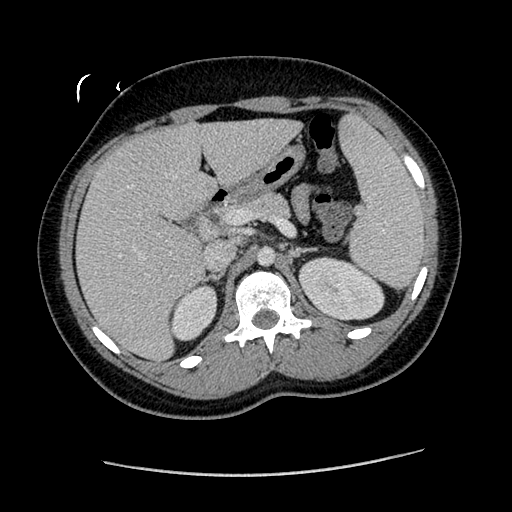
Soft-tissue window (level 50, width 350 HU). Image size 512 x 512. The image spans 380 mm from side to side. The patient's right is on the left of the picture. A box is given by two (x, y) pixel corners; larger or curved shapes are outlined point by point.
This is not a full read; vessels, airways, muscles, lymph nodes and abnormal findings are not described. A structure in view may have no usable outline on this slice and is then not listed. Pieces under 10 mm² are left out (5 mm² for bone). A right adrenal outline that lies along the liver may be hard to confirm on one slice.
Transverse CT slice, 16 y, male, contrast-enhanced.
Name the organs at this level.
Liver, right kidney, gallbladder, duodenum, stomach, pancreas, vertebral canal, small bowel, left kidney, large bowel and spleen.
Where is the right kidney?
Outline (200, 286) (209, 288) (214, 294) (215, 310) (213, 316) (195, 337) (191, 339) (180, 339) (175, 335) (172, 328) (174, 309) (183, 297).
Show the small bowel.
Outline (306, 182) (312, 183) (314, 185) (314, 189) (309, 193) (309, 219) (306, 224) (303, 224) (298, 219) (292, 209) (291, 197) (294, 188).
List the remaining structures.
- Liver: outline (270, 119) (299, 121) (302, 125) (266, 162) (233, 185) (222, 185) (207, 157) (201, 154) (198, 168) (214, 178) (217, 188) (188, 217) (186, 226) (202, 245) (205, 277) (181, 295) (169, 311) (173, 351) (167, 358) (150, 359) (129, 350) (93, 314) (77, 272) (78, 231) (84, 201) (95, 173) (118, 147) (145, 132) (181, 125)
- Gallbladder: (187, 216)-(197, 227)
- Duodenum: outline (221, 188) (225, 188) (229, 191) (228, 204) (215, 216) (208, 218) (204, 215) (203, 209)
- Stomach: outline (290, 147) (302, 148) (304, 158) (297, 170) (284, 183) (260, 197) (238, 203) (233, 202) (232, 194) (237, 185) (260, 171) (280, 153)
- Pancreas: outline (272, 193) (279, 194) (285, 200) (290, 212) (288, 217) (275, 218) (266, 213) (256, 213) (240, 207) (238, 205) (253, 202)
- Vertebral canal: outline (262, 310) (272, 310) (279, 315) (278, 320) (272, 327) (260, 328) (252, 323) (251, 320) (254, 315)
- Left kidney: outline (320, 258) (350, 263) (367, 275) (382, 293) (380, 307) (365, 317) (352, 320) (338, 319) (320, 310) (306, 295) (299, 278) (300, 270) (305, 264)
- Large bowel: outline (322, 108) (331, 114) (336, 127) (339, 194) (353, 200) (352, 213) (343, 234) (334, 241) (325, 236) (313, 208) (313, 197) (318, 190) (318, 168) (308, 132) (308, 118) (315, 109)
- Spleen: outline (346, 114) (359, 116) (383, 137) (399, 159) (415, 191) (422, 219) (422, 251) (415, 274) (404, 287) (388, 285) (357, 265) (350, 256) (350, 235) (363, 201) (356, 174) (339, 139) (339, 124)
- Bone: outline (95, 327) (105, 334) (114, 343) (119, 350) (117, 352) (111, 350) (100, 341) (93, 331); outline (190, 356) (199, 356) (201, 359) (192, 367) (181, 366) (181, 362); outline (256, 272) (270, 273) (280, 278) (289, 290) (289, 305) (292, 314) (300, 320) (311, 322) (309, 326) (299, 330) (299, 337) (291, 332) (277, 332) (274, 335) (271, 351) (262, 335) (246, 339) (242, 346) (237, 339) (226, 341) (224, 338) (232, 333) (240, 322) (236, 292) (244, 279) with a hole (263, 306) (274, 309) (279, 314) (279, 320) (272, 328) (260, 329) (251, 322) (252, 316); outline (366, 327) (370, 329) (370, 332) (364, 337) (354, 339) (348, 336) (349, 332) (355, 329) (361, 329); outline (406, 156) (409, 157) (419, 168) (423, 177) (423, 186) (420, 186) (416, 183) (405, 162); outline (422, 268) (426, 269) (426, 276) (418, 294) (412, 299) (411, 296) (414, 284)
- Body surface (skin): outline (226, 56) (284, 56) (329, 64) (369, 83) (406, 112) (432, 140) (451, 176) (461, 221) (459, 264) (435, 333) (420, 355) (394, 377) (367, 389) (336, 397) (275, 397) (230, 417) (163, 417) (135, 409) (112, 396) (72, 354) (56, 328) (42, 289) (38, 233) (46, 203) (60, 174) (98, 118) (123, 89) (170, 66)